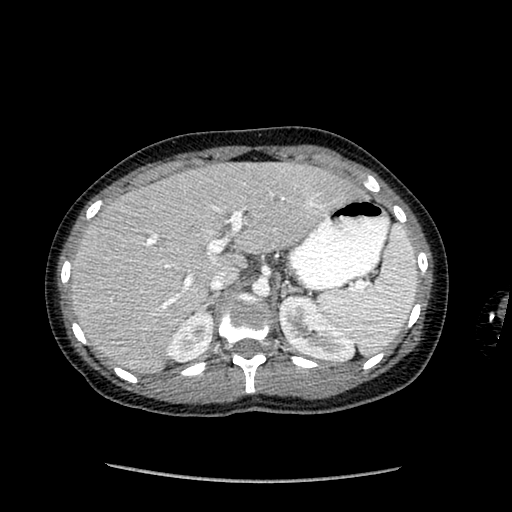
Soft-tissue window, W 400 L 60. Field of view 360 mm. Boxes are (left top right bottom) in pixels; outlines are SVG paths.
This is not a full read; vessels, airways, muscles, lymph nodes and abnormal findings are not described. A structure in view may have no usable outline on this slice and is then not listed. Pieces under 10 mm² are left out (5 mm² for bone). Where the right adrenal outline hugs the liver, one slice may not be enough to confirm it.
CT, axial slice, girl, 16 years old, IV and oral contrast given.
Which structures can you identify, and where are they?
The spinal canal is at (234 339 261 357). Liver at outline M240 162H288L315 166L348 180L368 197L337 205L289 247L250 252L246 255L247 265L242 268L234 265L219 268L209 280L204 300L175 326L167 339L163 347L165 365L161 371L137 374L111 362L84 333L74 306L72 269L85 232L106 207L137 188L191 169Z. Spleen: outline M394 223H398L405 232L415 259L413 300L397 334L377 353L366 357L359 352L354 340L322 310L316 299L321 293L331 290H358L373 285Z. Stomach at outline M355 201L374 202L389 217V230L377 265L364 276L336 288L314 291L299 285L288 270L286 259L289 251L330 213Z. The left adrenal gland is at (281 283 300 297). The right kidney is at (166 311 213 362). The left kidney is at outline M294 295L312 301L332 324L352 340L355 349L350 359L342 362L318 359L299 351L288 341L281 327L279 312L283 301Z. Bones: (61 261 71 282); (72 323 86 343); (86 200 101 218); (114 367 137 382); (182 362 204 376); outline M226 314H229L228 316L230 319V323L235 328H239L245 324L246 325L244 326L246 328L257 330L262 329L263 326L266 325L268 327V331L262 340L253 338H243L232 343L229 346L230 344L227 339L224 336L220 335L218 331L221 319Z; outline M259 353L265 356V360L256 368V373L254 376L255 390L253 392L248 393L245 390V376L243 372L244 371L240 366L235 364L232 359L234 354L240 355L245 359H250Z; (292 356 316 368); (363 353 383 369); (364 175 379 192); (393 206 406 222); (408 304 420 326); (417 252 428 272). Skin surface: outline M274 126L318 128L350 140L385 166L430 215L445 251L448 289L441 333L426 365L409 384L388 396L329 413L246 411L218 417H188L129 407L104 397L63 354L48 319L44 295L46 265L64 216L97 179L146 146L192 132Z; (476 292 507 350).